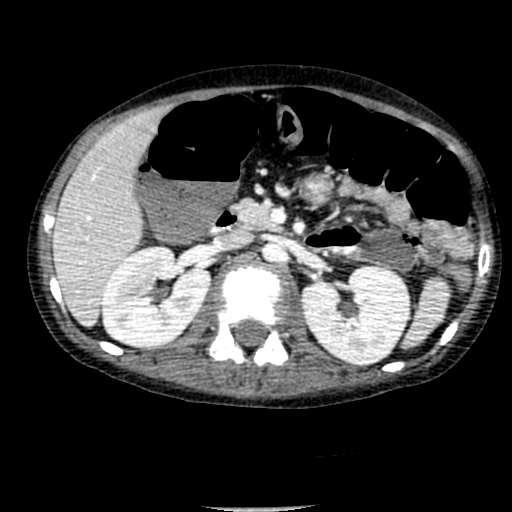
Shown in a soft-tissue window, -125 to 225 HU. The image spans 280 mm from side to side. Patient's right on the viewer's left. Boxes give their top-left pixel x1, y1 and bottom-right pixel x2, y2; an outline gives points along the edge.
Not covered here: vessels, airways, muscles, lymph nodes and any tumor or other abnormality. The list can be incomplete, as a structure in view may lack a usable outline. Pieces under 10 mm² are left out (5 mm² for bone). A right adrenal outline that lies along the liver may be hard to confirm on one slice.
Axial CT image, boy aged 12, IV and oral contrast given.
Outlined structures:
| Structure | Location |
|---|---|
| Spinal canal | outline [244, 323, 257, 323, 265, 327, 266, 334, 260, 343, 253, 346, 244, 346, 238, 341, 235, 333, 236, 327] |
| Liver | outline [161, 104, 171, 106, 160, 119, 157, 133, 133, 174, 134, 195, 142, 222, 140, 238, 110, 271, 102, 293, 98, 320, 94, 326, 86, 328, 75, 319, 65, 303, 53, 261, 54, 224, 62, 192, 72, 171, 98, 138, 127, 117] |
| Spleen | outline [432, 276, 443, 279, 447, 284, 449, 291, 447, 309, 437, 326, 419, 345, 404, 350, 401, 345, 412, 324, 424, 283] |
| Stomach | outline [312, 173, 324, 174, 329, 178, 331, 182, 331, 194, 329, 200, 323, 204, 310, 203, 305, 200, 302, 196, 300, 189, 302, 179] |
| Pancreas | outline [242, 202, 255, 202, 264, 208, 271, 219, 273, 228, 260, 228, 244, 221, 238, 214, 238, 207] |
| Duodenum | outline [225, 208, 229, 208, 235, 212, 237, 216, 235, 222, 229, 229, 219, 233, 214, 233, 212, 231, 214, 223, 220, 212]; outline [344, 224, 351, 224, 357, 228, 361, 233, 361, 239, 354, 247, 330, 251, 316, 251, 310, 249, 304, 244, 304, 238, 307, 234, 317, 233, 323, 229, 332, 228] |
| Small intestine | outline [346, 173, 368, 186, 378, 186, 383, 182, 388, 190, 403, 193, 419, 218, 428, 217, 465, 226, 474, 216, 477, 225, 473, 258, 450, 258, 441, 264, 418, 260, 407, 272, 363, 259, 360, 245, 364, 236, 382, 225, 385, 218, 379, 210, 338, 194, 337, 183] |
| Large intestine | outline [280, 86, 326, 90, 403, 119, 431, 134, 465, 165, 471, 196, 467, 220, 459, 224, 433, 215, 422, 216, 403, 187, 395, 188, 384, 179, 378, 183, 369, 182, 345, 168, 334, 169, 326, 153, 305, 154, 277, 140, 262, 138, 241, 161, 235, 196, 215, 211, 206, 235, 188, 245, 160, 242, 146, 219, 135, 178, 162, 120, 184, 100]; outline [456, 263, 461, 263, 465, 265, 469, 268, 472, 273, 472, 280, 468, 293, 461, 293, 458, 291, 457, 283, 453, 279, 448, 279, 444, 277, 438, 271, 438, 269, 442, 266] |
| Right kidney | outline [153, 246, 168, 248, 182, 271, 195, 267, 207, 271, 211, 285, 179, 335, 156, 347, 133, 346, 119, 341, 106, 330, 102, 312, 104, 292, 112, 272, 122, 260] |
| Left kidney | outline [364, 266, 379, 266, 395, 272, 405, 284, 410, 301, 407, 321, 393, 348, 381, 359, 367, 365, 344, 361, 327, 352, 309, 329, 302, 302, 305, 287, 322, 281, 345, 285, 348, 276] |
| Skeleton | x1=44 y1=215 x2=54 y2=230; x1=50 y1=278 x2=61 y2=301; x1=100 y1=342 x2=122 y2=354; outline [248, 266, 270, 272, 276, 276, 279, 290, 275, 295, 267, 296, 270, 299, 272, 316, 275, 319, 272, 323, 267, 324, 248, 314, 235, 323, 228, 323, 226, 325, 233, 343, 241, 350, 243, 359, 239, 363, 231, 358, 215, 359, 210, 354, 210, 348, 220, 330, 222, 320, 219, 315, 226, 313, 228, 308, 226, 306, 228, 301, 223, 294, 224, 281, 231, 271, 236, 271, 240, 267, 245, 269]; outline [274, 332, 277, 334, 279, 342, 285, 351, 287, 358, 281, 364, 274, 364, 267, 361, 259, 365, 254, 359, 256, 352, 263, 347, 267, 338]; x1=383 y1=362 x2=403 y2=371; x1=441 y1=323 x2=457 y2=344; x1=478 y1=245 x2=489 y2=275 |
| Outer skin contour | outline [248, 64, 333, 68, 386, 84, 442, 117, 461, 134, 477, 156, 487, 177, 497, 214, 501, 275, 495, 302, 481, 332, 465, 354, 441, 375, 373, 397, 322, 407, 270, 409, 197, 403, 152, 393, 92, 369, 70, 356, 48, 331, 30, 289, 26, 250, 36, 201, 62, 152, 96, 118, 149, 88, 194, 72] |